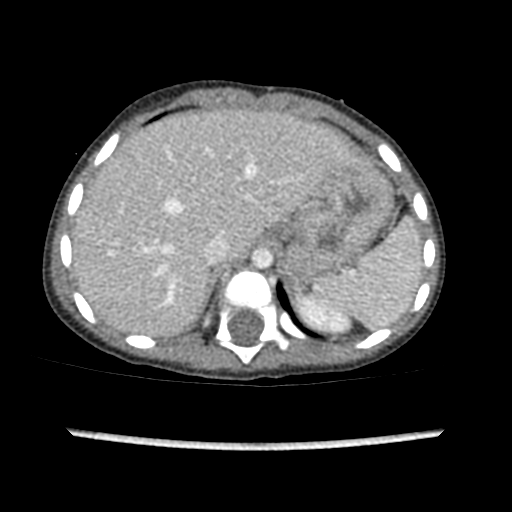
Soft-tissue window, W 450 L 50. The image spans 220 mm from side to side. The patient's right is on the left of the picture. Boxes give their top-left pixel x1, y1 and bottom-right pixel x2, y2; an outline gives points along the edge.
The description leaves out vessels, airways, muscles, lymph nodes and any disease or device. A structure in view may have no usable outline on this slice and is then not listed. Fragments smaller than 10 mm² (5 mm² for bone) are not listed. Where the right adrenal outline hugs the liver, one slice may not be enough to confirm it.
Axial CT, boy aged 2, IV and oral contrast given.
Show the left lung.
At x1=279 y1=289 x2=287 y2=307.
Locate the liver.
Outline [214, 109, 274, 112, 314, 122, 346, 139, 372, 165, 363, 171, 351, 168, 336, 170, 286, 217, 261, 231, 243, 256, 221, 269, 199, 319, 189, 330, 180, 334, 139, 334, 112, 327, 95, 312, 74, 270, 73, 234, 82, 199, 111, 155, 132, 133, 176, 114].
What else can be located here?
- Vertebral canal: x1=231 y1=312 x2=261 y2=341
- Stomach: outline [341, 170, 379, 172, 389, 179, 393, 189, 390, 221, 357, 261, 343, 268, 330, 267, 317, 262, 309, 250, 296, 243, 288, 243, 273, 251, 259, 242, 268, 228, 286, 220, 316, 189]
- Pancreas: outline [290, 245, 302, 248, 309, 254, 311, 260, 315, 264, 328, 270, 331, 270, 333, 273, 317, 277, 310, 283, 306, 283, 297, 273, 286, 273, 281, 268, 280, 261, 283, 252]
- Left adrenal: x1=290 y1=281 x2=308 y2=298
- Left kidney: x1=297 y1=296 x2=351 y2=332
- Spleen: outline [408, 215, 419, 234, 421, 265, 411, 304, 396, 321, 372, 330, 352, 315, 314, 295, 313, 284, 316, 281, 353, 269]
- Bone: x1=60 y1=235 x2=71 y2=266; x1=67 y1=184 x2=83 y2=214; x1=74 y1=293 x2=95 y2=322; x1=94 y1=134 x2=118 y2=165; x1=126 y1=335 x2=154 y2=348; x1=203 y1=314 x2=211 y2=326; outline [244, 272, 257, 274, 266, 280, 270, 292, 268, 304, 275, 308, 275, 328, 288, 342, 287, 346, 282, 349, 276, 340, 266, 340, 246, 363, 233, 350, 222, 345, 221, 341, 216, 337, 222, 317, 221, 313, 229, 309, 226, 323, 230, 335, 229, 341, 240, 347, 253, 347, 262, 342, 259, 338, 264, 328, 263, 316, 255, 308, 231, 303, 225, 295, 231, 279]; x1=280 y1=313 x2=304 y2=338; x1=356 y1=329 x2=390 y2=348; x1=379 y1=144 x2=400 y2=171; x1=413 y1=193 x2=427 y2=220; x1=414 y1=283 x2=429 y2=310; x1=423 y1=239 x2=434 y2=266
- Body surface (skin): outline [198, 80, 289, 86, 325, 94, 371, 120, 403, 150, 427, 187, 437, 210, 443, 233, 445, 265, 441, 289, 431, 313, 399, 348, 369, 365, 339, 373, 245, 381, 207, 379, 118, 359, 85, 341, 56, 314, 44, 288, 44, 245, 54, 206, 73, 167, 95, 138, 130, 104, 156, 90]